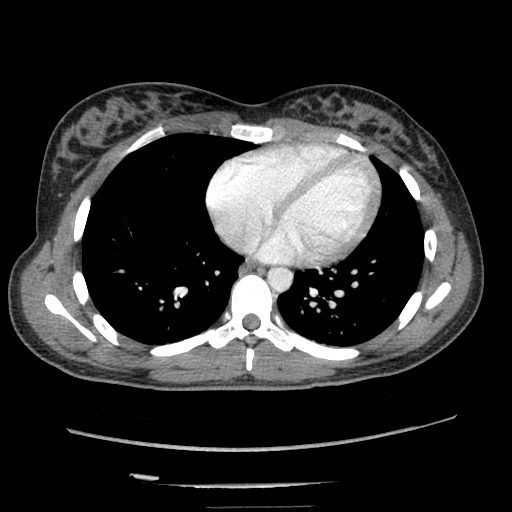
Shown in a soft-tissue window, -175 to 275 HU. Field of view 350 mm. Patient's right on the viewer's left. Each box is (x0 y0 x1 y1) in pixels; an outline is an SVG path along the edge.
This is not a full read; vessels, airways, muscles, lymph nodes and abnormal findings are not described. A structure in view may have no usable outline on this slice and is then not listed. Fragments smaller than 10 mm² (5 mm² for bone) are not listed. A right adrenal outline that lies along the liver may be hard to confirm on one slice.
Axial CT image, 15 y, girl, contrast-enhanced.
Anatomy:
- Right breast: outline M129 90L197 92L210 97L215 105L209 109L168 115L136 129L109 148L73 183L63 188L55 187L51 178L52 160L66 125L91 105Z
- Right lung: outline M175 134L217 136L249 144L216 167L203 196L213 233L242 261L229 285L227 302L212 323L187 336L176 339L166 336L162 341L147 342L119 331L96 306L84 276L82 242L94 197L116 167L129 154Z with a hole M119 267L128 272L126 274L111 272Z with a hole M134 280L143 286L141 292L132 282Z with a hole M176 285H186L189 290L180 300L184 306L180 310L174 308L169 294Z with a hole M159 297L166 301L163 312L157 310Z
- Heart: outline M302 142L330 144L351 150L374 168L379 180V201L363 235L344 255L316 267L264 261L228 246L216 231L206 204L208 187L217 170L227 161L253 150Z
- Esophagus: (239 260 258 272)
- Spinal canal: (243 314 258 328)
- Left lung: outline M375 161L384 164L401 179L415 204L423 231V260L417 284L395 318L367 339L340 344L337 338L327 341L325 335L323 339L308 337L288 324L280 312L278 298L294 288V277L300 272L315 271L318 276L327 274L331 281L338 272V265L367 236L380 211L384 190Z with a hole M353 267L359 270L355 276L349 274Z with a hole M354 279L360 283L355 289L349 286Z with a hole M308 284L326 296L335 287H340L346 291V296L336 299L338 307L333 311L322 302L320 314L305 304L306 314L298 318V306L307 294Z with a hole M332 311L340 317L338 320L327 319Z
- Left breast: outline M308 93H340L378 104L394 112L434 146L448 184L445 186L435 182L399 152L350 127L320 124L282 113V107L287 101Z
- Bones: outline M48 294L55 296L66 311L80 325L93 334L95 337V341H92L88 338L71 321L61 314L52 313L47 308L44 302L45 297Z; outline M86 198L89 200V209L87 217L80 237L77 240H75L73 235L75 215L81 203Z; (73 272 88 303); outline M96 314L101 316L115 331L117 341L116 345L105 338L94 325L93 317Z; outline M159 127H161L163 134H154L147 142L145 141L136 148L127 152V150L137 140L148 132Z; outline M247 275H256L267 284L272 294L270 321L286 334L290 332L319 345L350 348L358 353L352 358L327 360L317 358L295 346L286 351L282 350L267 338L253 333L260 326V319L254 313H248L242 318V327L248 332L247 335L242 338L234 337L221 347L216 348L205 341L186 352L170 356H156L151 352L156 347L177 343L226 324L232 315L233 289Z; (231 125 272 143); (245 348 254 370); outline M340 134H343L355 140L364 149L361 151L347 145L338 143L336 140Z; outline M417 292L421 293L420 304L409 321L403 327L399 328L400 314L410 298Z; outline M404 168L418 185L420 197L419 199H416L412 195L400 175V170Z; (424 230 436 260); outline M444 282L449 284V291L441 301L428 309L426 307L428 299Z
- Skin surface: outline M136 82L183 84L246 104L264 102L306 86L348 84L367 88L396 103L439 144L471 210L483 260V287L470 322L435 355L399 373L341 385L284 391L145 389L74 377L39 358L14 329L8 306V285L14 264L36 233V198L48 141L61 118L78 102L106 88Z